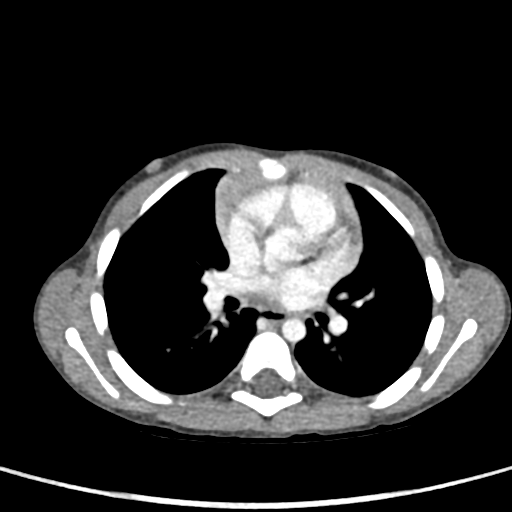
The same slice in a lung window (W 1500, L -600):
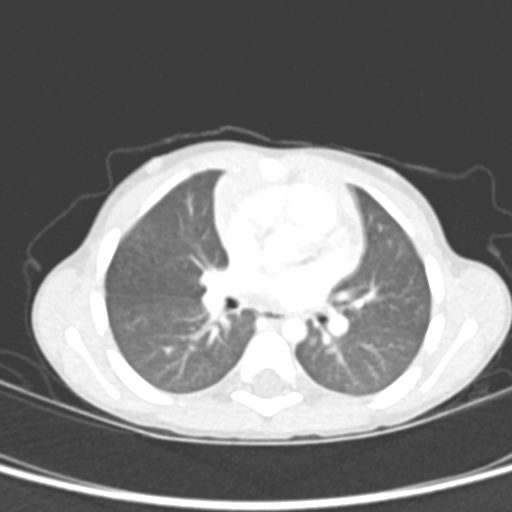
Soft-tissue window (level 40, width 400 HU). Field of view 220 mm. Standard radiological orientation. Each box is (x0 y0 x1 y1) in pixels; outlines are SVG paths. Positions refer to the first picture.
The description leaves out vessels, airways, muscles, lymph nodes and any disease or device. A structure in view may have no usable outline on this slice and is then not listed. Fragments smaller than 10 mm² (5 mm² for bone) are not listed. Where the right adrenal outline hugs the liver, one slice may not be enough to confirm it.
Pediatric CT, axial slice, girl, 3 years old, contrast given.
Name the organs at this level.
Right lung, right nipple region, thymus, heart, spinal canal, esophagus, left lung and left nipple region.
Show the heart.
Outline M283 182H306L321 189L360 245L354 267L334 282L318 304L303 310L261 305L245 299L236 287L226 242L228 222L237 202L254 189Z; 24.3 cm².
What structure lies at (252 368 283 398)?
Spinal canal.
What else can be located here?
- Right lung: outline M208 170L221 173L213 187V225L227 255V264L217 267L203 255L204 262L190 256L201 269L197 281L204 288L202 311L191 319L203 318L204 321L196 331L180 336L191 342L181 358L179 373H182L188 354L196 348L194 343L205 334L208 335L205 342L208 346L215 340L223 341L221 336L226 337L232 326L230 315L239 318L244 310L251 311L254 316L253 332L241 356L218 381L201 389L176 393L145 379L122 354L110 326L104 285L108 267L122 239L171 190L195 174Z; 35.1 cm²
- Right nipple region: (146 158 162 172)
- Thymus: outline M233 168L256 169L269 179L280 178L298 168L314 170L335 178L344 186L353 204L360 227L361 239L355 238L342 213L324 189L314 183L299 179L258 185L244 192L231 207L222 236L215 217L216 189L221 178Z; 5.8 cm²
- Esophagus: (259 308 289 330)
- Left lung: outline M357 188L365 191L410 240L423 264L430 296L429 322L409 364L382 389L359 395L336 391L315 381L296 356V347L306 339L311 326L319 332L325 352L334 354L336 362L345 367L340 340L348 331L350 320L344 311H359L378 298V288L373 281L368 291L359 296H354L353 289L334 291L355 273L366 250L364 223L354 192Z; 24.7 cm²
- Left nipple region: (384 169 396 177)
- Bones: outline M70 329H73L77 332L89 358L98 373L116 391L114 395L110 394L107 391L86 359L68 342L66 333Z; (90 295 107 330); (98 232 118 271); outline M112 352L119 355L145 382L164 395L167 398V401L164 403H156L149 401L141 397L128 387L114 370L110 362L109 355Z; outline M178 174H181L182 177L175 184L149 206L146 208L143 207L145 202L158 188Z; outline M237 392H246L263 399H270L289 394H296L299 398L296 402L274 413L267 415L237 400L235 398V394Z; (242 332 293 379); (261 160 283 178); outline M374 191L383 195L403 215L411 228L410 231L374 196Z; outline M412 369H416L419 372L418 378L413 385L399 399L393 403L384 407H377L374 403L379 395L405 373Z; outline M468 320H471L475 323L476 327L474 333L452 353L446 360L444 366L439 371L433 382L428 387L424 388V384L435 373L443 359L451 349L463 325Z; (426 259 443 298); (426 317 443 350)
- Skin surface: outline M216 142L284 151L302 148L331 150L390 170L425 201L445 240L458 254L486 268L510 288V335L487 362L446 399L404 421L353 433L281 439L188 435L136 423L91 403L64 380L38 340L34 327L38 294L48 277L86 239L110 197L133 174L168 154Z